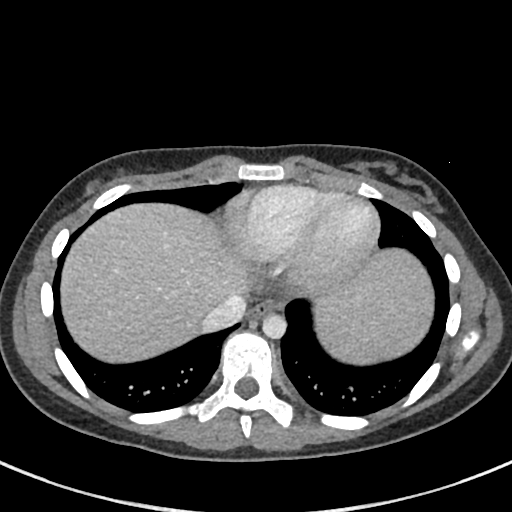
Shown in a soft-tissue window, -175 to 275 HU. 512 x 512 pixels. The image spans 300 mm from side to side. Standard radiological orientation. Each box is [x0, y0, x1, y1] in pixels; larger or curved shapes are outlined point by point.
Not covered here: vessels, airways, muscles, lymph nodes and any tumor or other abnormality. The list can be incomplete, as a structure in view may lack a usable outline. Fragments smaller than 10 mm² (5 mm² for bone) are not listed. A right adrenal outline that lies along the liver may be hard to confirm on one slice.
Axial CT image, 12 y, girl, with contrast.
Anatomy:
| Structure | Location |
|---|---|
| Spinal canal | outline 245,378 254,380 258,386 258,391 254,395 246,398 240,396 235,390 236,385 |
| Right lung | outline 62,257 59,308 67,332 80,349 105,364 132,364 165,354 200,336 224,331 219,362 205,386 185,403 155,411 132,411 94,392 74,367 58,338 53,288; outline 227,182 235,183 239,187 238,190 226,200 206,212 177,203 140,201 121,205 92,220 98,211 128,194 218,185 |
| Left lung | outline 375,200 408,216 428,237 441,258 449,300 445,327 430,365 399,399 364,414 330,413 310,404 284,369 281,342 288,328 286,309 290,304 298,302 305,305 311,330 326,355 342,365 361,368 391,362 413,351 430,331 435,317 436,291 427,267 405,247 380,245 382,221 |
| Heart | outline 268,181 302,182 367,200 377,212 380,229 377,242 363,263 341,283 319,293 281,296 263,289 226,238 222,213 238,193 |
| Esophagus | outline 269,298 273,298 275,300 275,307 273,310 257,320 248,320 245,318 245,313 251,306 |
| Right breast | outline 121,166 125,166 128,169 129,173 127,175 115,177 100,186 89,197 85,199 78,199 78,196 82,188 88,182 |
| Left breast | outline 357,159 382,160 397,164 409,170 432,189 443,206 443,211 438,212 426,206 393,179 382,176 365,175 342,165 344,162 |
| Liver | outline 137,203 169,203 212,219 247,271 249,289 245,311 236,323 196,335 152,357 109,363 88,353 71,336 60,299 62,272 68,251 85,229 106,214; outline 390,247 410,252 429,277 434,293 434,311 429,327 418,344 402,355 371,364 340,361 325,350 316,334 312,301 344,283 378,250 |
| Bones | outline 45,282 47,282 51,288 53,300 53,308 48,316 46,316 42,311 40,297 41,287; outline 63,229 66,229 68,231 68,238 61,252 56,257 54,257 52,255 51,248 56,236; outline 57,348 62,351 82,380 88,394 87,397 83,396 76,390 61,370 55,357 55,350; outline 125,184 130,187 120,196 106,205 98,208 94,207 95,201 103,193 116,186; outline 175,408 181,408 183,410 182,414 174,419 155,424 140,424 133,421 130,418 134,414 160,412; outline 244,333 258,336 267,343 271,354 272,371 269,380 271,390 279,400 289,405 292,411 286,427 261,408 251,410 226,406 205,421 200,421 197,413 190,413 188,410 191,406 202,404 220,388 224,381 222,370 224,348 232,337 with a hole 245,374 254,377 259,384 259,392 248,400 242,399 233,390 235,383; outline 246,165 280,166 283,169 283,176 280,179 248,179 240,177 238,175 240,166; [240, 415, 251, 436]; outline 324,415 357,417 364,419 367,423 358,429 348,430 335,428 326,425 322,421; [358, 183, 381, 198]; outline 435,363 439,364 439,370 435,379 430,386 415,401 405,406 404,404 407,401 414,386 429,368; outline 415,211 422,214 431,222 435,229 435,235 433,237 426,233 416,222 413,217 413,212; outline 447,254 453,257 459,268 460,275 459,279 456,282 452,282 450,280 446,271 444,258; outline 456,303 459,305 461,310 460,321 456,332 453,335 450,335 446,330 446,322 452,306; [462, 332, 477, 349] |
| Skin surface | outline 284,144 378,148 406,157 434,176 454,197 510,276 510,370 473,406 429,431 358,453 290,461 219,463 165,457 79,433 41,412 20,391 1,364 0,287 1,279 28,231 57,192 97,162 129,151 |